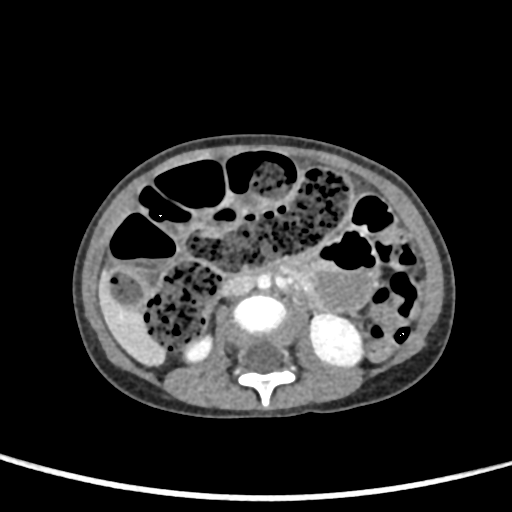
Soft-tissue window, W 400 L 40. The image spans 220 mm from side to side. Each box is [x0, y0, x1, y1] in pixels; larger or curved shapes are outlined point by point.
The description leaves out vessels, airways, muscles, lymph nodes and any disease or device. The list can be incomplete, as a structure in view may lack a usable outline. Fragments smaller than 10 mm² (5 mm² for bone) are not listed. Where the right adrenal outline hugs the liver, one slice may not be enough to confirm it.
Transverse CT slice, girl aged 2, with contrast.
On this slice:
[{"structure": "spinal canal", "location": ["[247, 342, 282, 373]"]},
{"structure": "liver", "location": ["outline 104,270 109,296 116,303 137,311 145,332 164,352 164,359 161,363 147,365 139,361 121,345 110,331 99,302 99,286"]},
{"structure": "pancreas", "location": ["[302, 274, 311, 293]"]},
{"structure": "duodenum", "location": ["outline 345,227 359,230 372,245 379,260 378,278 372,295 364,305 353,311 329,313 316,302 311,275 306,271 288,267 284,262 314,250"]},
{"structure": "small intestine", "location": ["outline 362,192 374,192 384,197 394,208 410,233 408,237 395,245 390,253 395,263 402,267 399,269 387,263 382,264 378,251 370,238 363,230 349,222 355,196"]},
{"structure": "large intestine", "location": ["outline 254,149 313,160 345,174 354,188 347,220 307,251 226,277 217,291 204,332 179,357 169,357 164,347 149,335 139,310 111,296 105,265 108,242 139,189 153,175 199,158", "outline 408,240 419,251 425,269 425,288 419,318 412,334 400,349 383,361 373,363 365,354 357,314 374,296 379,286 382,266 404,271 411,268 398,264 393,254 400,244"]},
{"structure": "right kidney", "location": ["[183, 334, 212, 364]"]},
{"structure": "left kidney", "location": ["[310, 313, 363, 366]"]},
{"structure": "bones", "location": ["[235, 295, 285, 331]", "outline 286,370 294,375 294,379 288,383 280,383 276,385 269,395 269,401 266,406 262,403 260,393 253,386 243,385 238,381 239,377 246,373 257,373 263,375 272,372 282,372"]},
{"structure": "skin surface", "location": ["outline 217,136 290,136 326,142 381,164 413,190 443,238 453,269 455,290 453,320 447,342 425,375 391,397 352,409 239,419 196,417 165,411 128,396 103,376 84,346 74,312 73,271 84,233 108,194 133,170 171,148"]}]